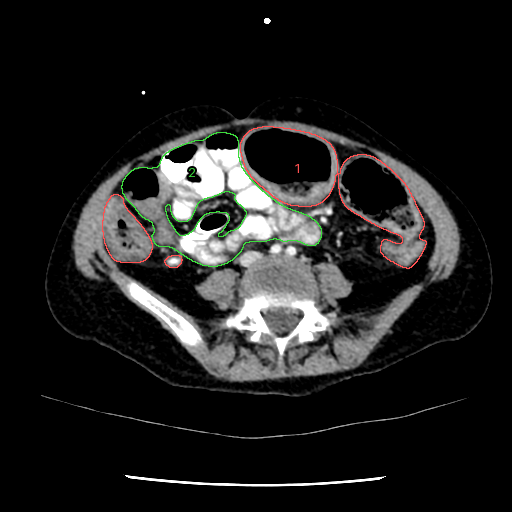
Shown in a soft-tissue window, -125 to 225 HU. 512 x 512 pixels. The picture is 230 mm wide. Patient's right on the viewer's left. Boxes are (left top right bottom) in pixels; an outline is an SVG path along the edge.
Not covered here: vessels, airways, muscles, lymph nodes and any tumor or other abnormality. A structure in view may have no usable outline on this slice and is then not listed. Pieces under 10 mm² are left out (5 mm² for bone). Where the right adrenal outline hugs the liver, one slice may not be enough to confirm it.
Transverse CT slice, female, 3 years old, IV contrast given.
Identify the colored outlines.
1: large intestine
2: small intestine
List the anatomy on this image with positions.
Large intestine: outline M113 194H118L123 198L125 206L141 224L151 240V252L143 261H116L111 257L106 248L102 231L103 212L106 202Z; (164 255 182 267); outline M262 126L300 130L325 139L335 151L338 173L343 162L357 154L373 156L389 167L409 189L424 221L419 237L426 244L417 261L406 268L383 256L380 252L383 239L400 243L402 238L348 209L339 194L337 174L329 195L311 206L284 203L260 186L244 166L240 142L249 130Z. Small intestine at outline M216 132L237 137L241 166L263 191L280 204L306 214L318 223L321 228L318 243L307 245L296 240L275 238L250 241L232 260L217 266L202 265L171 247L154 243L152 223L142 217L122 193L123 179L134 168L156 167L169 150Z with a hole M225 191L235 195L234 199L246 214L237 228L222 236L218 234L229 220L226 212L204 214L184 235L175 230L167 217L165 207L168 204L176 220L187 221L201 200Z. The bones are at outline M132 283L145 290L150 295L185 319L198 333L200 338L192 345L184 342L161 317L131 295L129 286Z; outline M262 295L265 297H269L272 300L275 299L279 302V304L275 305L273 303H270L266 307H263L259 310V313L267 326L269 332H262L259 338L256 341H254L251 339L255 332L254 330L252 331L249 329H239L234 325L229 326L226 323L229 319L234 318L241 311L247 299L249 300Z; outline M297 300L311 301L313 303V306L326 319L328 323L324 329L313 332V338L311 340L300 341L299 336L297 334L293 335L287 341L283 351L280 353L275 340L276 338L288 337L304 317V312L302 309L291 305L292 302Z. Skin surface: outline M279 97L310 98L348 112L427 168L460 199L482 234L491 263L490 297L478 323L457 339L424 349L384 369L301 396L232 394L172 385L125 357L66 331L54 317L48 303L46 271L64 218L103 164L141 129L176 110L205 105L241 114Z.